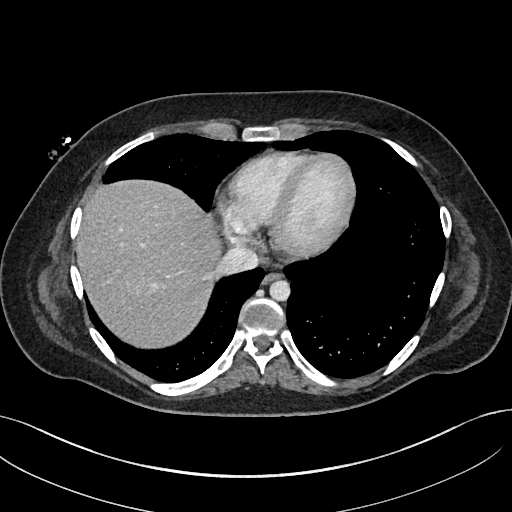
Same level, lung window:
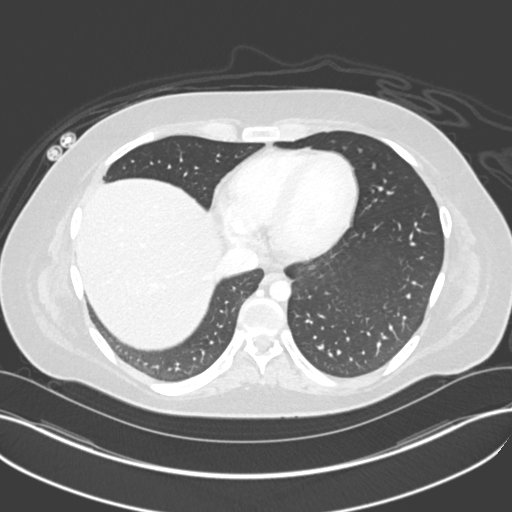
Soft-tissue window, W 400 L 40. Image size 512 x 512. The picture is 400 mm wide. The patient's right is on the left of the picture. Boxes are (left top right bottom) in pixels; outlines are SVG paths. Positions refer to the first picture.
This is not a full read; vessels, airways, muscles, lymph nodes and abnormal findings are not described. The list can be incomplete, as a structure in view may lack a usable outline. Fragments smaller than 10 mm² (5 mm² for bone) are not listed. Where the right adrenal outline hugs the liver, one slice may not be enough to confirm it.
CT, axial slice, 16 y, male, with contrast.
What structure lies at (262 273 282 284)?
Esophagus.
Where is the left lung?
Outline M332 130H349L376 138L410 164L437 204L444 240L443 262L431 288L421 324L386 363L355 377H337L316 368L294 342L286 319L292 281L284 269L295 262L323 254L338 240L350 226L358 188L352 167L338 153L309 147L281 149L275 144Z.
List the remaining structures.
Spinal canal: (256 336 269 350)
Right lung: outline M256 268L263 271V276L257 288L241 304L227 346L206 369L180 381L156 379L121 359L91 319L90 312L93 311L120 342L137 350L170 348L185 340L196 329L208 309L214 288L223 278Z; outline M175 134L223 142H261L263 146L221 178L215 186L208 209L184 190L165 181L141 177L108 183L104 181L103 176L110 165L127 152L141 144Z
Heart: outline M268 148L331 153L341 157L349 166L355 200L348 226L326 250L313 257L289 262L266 259L237 247L222 229L215 199L219 184L235 169Z
Liver: outline M126 180L155 181L179 189L209 216L219 240L221 257L207 305L193 329L172 345L141 348L118 337L100 319L80 275L77 247L84 207L98 187Z
Bones: (70 208 81 237); (70 266 82 297); outline M91 328L94 329L105 341L113 354L115 362L110 360L98 347L90 334Z; outline M142 136H144L143 139L145 141L138 143L117 158L106 163L114 152L122 146Z; (148 133 153 139); outline M246 327L256 330L258 328L275 330L272 335L262 332L251 338L253 345L257 349L254 354L256 356L269 355L271 353L269 350L274 346L276 340L282 349L278 354L266 362L263 373L255 359L244 350L246 345V339L244 338L240 341V345L232 356L230 365L202 386L179 395L162 394L152 388V385L154 384L178 383L201 374L222 355L237 331H243L245 334L248 332Z; (245 126 281 140); outline M262 298L271 300L276 303L281 309V314L265 303H250L254 300Z; outline M284 331H287L289 333L295 347L303 358L317 371L331 381L333 383L332 385H324L314 381L308 377L303 370L295 363L286 347L285 342L287 339L281 337Z; outline M415 336L418 337V340L415 347L409 355L395 369L388 373H384L394 357Z; outline M386 140L393 142L405 150L413 158L415 164L405 159Z; outline M442 273L444 276L443 284L435 301L432 305H430V297L432 291L439 275Z; (440 207 451 236)
Skin surface: outline M283 90H336L394 104L428 122L461 155L511 234L510 317L491 352L466 369L426 375L358 407L317 415L282 417H223L157 411L125 401L82 381L51 375L35 365L20 348L1 312L0 256L18 217L44 177L95 126L141 102L201 92Z